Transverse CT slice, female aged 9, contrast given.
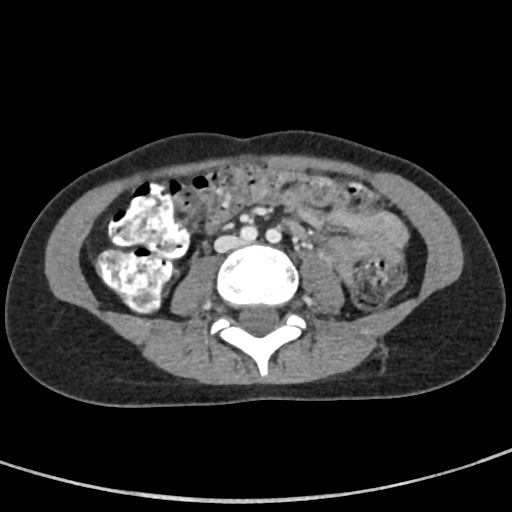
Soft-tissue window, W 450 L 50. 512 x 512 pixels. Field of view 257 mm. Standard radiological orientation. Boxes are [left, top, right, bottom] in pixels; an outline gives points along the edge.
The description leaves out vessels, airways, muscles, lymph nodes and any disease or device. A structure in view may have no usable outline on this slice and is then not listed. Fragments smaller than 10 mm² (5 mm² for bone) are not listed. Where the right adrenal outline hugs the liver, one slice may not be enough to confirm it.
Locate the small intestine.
At [206, 211, 237, 234]; outline 283,206 308,206 326,211 339,207 359,215 388,210 404,223 409,231 409,239 398,262 377,253 361,257 353,266 353,278 348,289 323,246 328,239 347,230 333,224 317,229 302,221 301,225 307,235 306,239 302,239 280,223 284,213.
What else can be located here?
Large intestine: outline 239,162 351,180 380,194 385,205 379,211 365,214 337,205 249,205 238,212 223,209 208,221 203,233 191,235 186,253 173,261 172,276 162,289 159,309 144,314 128,308 94,268 96,256 112,245 108,237 108,223 112,216 129,204 134,188 149,178 173,177 187,182 195,175; [350, 255, 407, 310]
Skeleton: outline 291,315 301,318 305,326 299,328 300,333 297,337 283,343 270,354 267,361 267,373 265,375 260,373 257,362 249,354 221,336 220,334 224,329 223,328 213,333 211,332 212,326 218,320 225,319 229,323 229,327 238,327 256,338 263,338 286,325 287,319; outline 251,245 276,249 291,262 297,273 297,286 287,300 277,304 261,302 236,304 225,299 219,292 218,274 222,264 232,253
Outer skin contour: outline 278,130 313,130 333,134 409,160 441,181 467,207 497,260 507,297 499,336 487,356 473,370 443,387 404,397 111,407 57,393 34,379 21,366 2,327 2,301 29,228 59,191 89,170 165,136 184,132 248,136